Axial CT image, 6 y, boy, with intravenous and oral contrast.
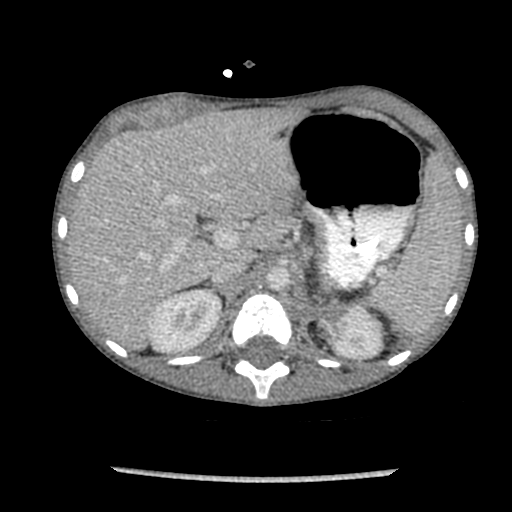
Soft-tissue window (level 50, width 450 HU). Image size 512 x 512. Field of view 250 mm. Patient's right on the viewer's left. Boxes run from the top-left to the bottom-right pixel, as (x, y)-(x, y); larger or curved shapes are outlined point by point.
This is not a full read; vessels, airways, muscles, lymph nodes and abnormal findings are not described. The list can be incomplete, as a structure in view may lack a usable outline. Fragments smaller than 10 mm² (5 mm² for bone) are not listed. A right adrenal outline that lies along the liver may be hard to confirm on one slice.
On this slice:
[{"structure": "liver", "location": ["outline (280, 107) (303, 108) (289, 125) (286, 142) (294, 186) (293, 217) (297, 225) (274, 247) (241, 269) (215, 281) (180, 289) (159, 300) (147, 317) (141, 348) (134, 352) (124, 347) (90, 313) (72, 268) (72, 208) (78, 187) (90, 165) (108, 142) (125, 132) (158, 133) (206, 114)"]},
{"structure": "right kidney", "location": ["outline (197, 290) (209, 290) (219, 299) (219, 315) (213, 329) (202, 341) (191, 347) (174, 351) (156, 349) (150, 339) (150, 325) (155, 311) (166, 300) (185, 292)"]},
{"structure": "spinal canal", "location": ["(244, 337)-(277, 368)"]},
{"structure": "stomach", "location": ["outline (338, 108) (375, 112) (408, 131) (423, 150) (423, 179) (415, 220) (402, 246) (379, 264) (358, 288) (328, 293) (320, 288) (318, 282) (316, 242) (311, 228) (300, 214) (300, 194) (288, 142) (291, 129) (298, 120) (315, 112)"]},
{"structure": "left kidney", "location": ["outline (350, 305) (356, 305) (367, 310) (375, 318) (379, 326) (383, 346) (380, 352) (372, 357) (355, 359) (340, 354) (329, 344) (316, 326) (320, 320) (340, 315)"]},
{"structure": "spleen", "location": ["outline (433, 150) (449, 166) (462, 197) (462, 261) (457, 280) (438, 318) (421, 337) (412, 340) (391, 317) (371, 303) (370, 293) (395, 269) (414, 233) (424, 197) (426, 161)"]},
{"structure": "bones", "location": ["(58, 217)-(67, 237)", "(66, 285)-(78, 303)", "(71, 162)-(84, 181)", "(106, 340)-(126, 356)", "(169, 356)-(199, 364)", "(233, 294)-(291, 344)", "outline (242, 360) (248, 362) (256, 369) (260, 370) (265, 370) (276, 362) (281, 362) (287, 366) (289, 370) (285, 375) (277, 377) (271, 383) (267, 391) (267, 396) (265, 398) (259, 398) (256, 395) (256, 389) (252, 381) (247, 376) (238, 373) (235, 369) (236, 365)", "(319, 359)-(338, 367)", "(388, 351)-(410, 365)", "(445, 294)-(457, 314)", "(455, 168)-(467, 188)", "(465, 224)-(474, 244)"]},
{"structure": "skin surface", "location": ["outline (354, 84) (387, 90) (422, 110) (449, 139) (471, 178) (477, 212) (477, 251) (463, 300) (443, 336) (424, 355) (378, 385) (336, 399) (273, 407) (212, 401) (178, 393) (127, 371) (99, 351) (76, 324) (60, 292) (52, 255) (52, 214) (58, 186) (70, 159) (100, 120) (121, 104) (166, 92) (264, 98)"]}]